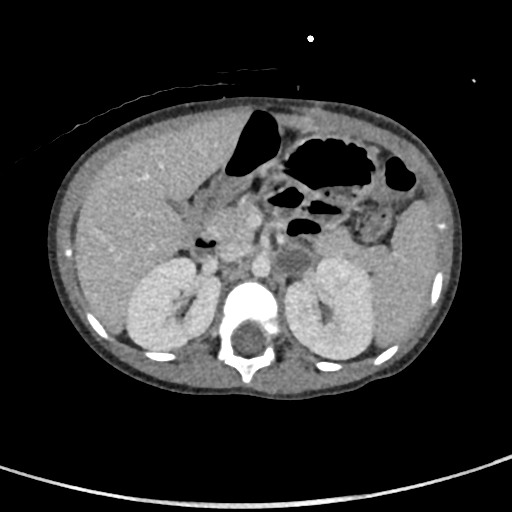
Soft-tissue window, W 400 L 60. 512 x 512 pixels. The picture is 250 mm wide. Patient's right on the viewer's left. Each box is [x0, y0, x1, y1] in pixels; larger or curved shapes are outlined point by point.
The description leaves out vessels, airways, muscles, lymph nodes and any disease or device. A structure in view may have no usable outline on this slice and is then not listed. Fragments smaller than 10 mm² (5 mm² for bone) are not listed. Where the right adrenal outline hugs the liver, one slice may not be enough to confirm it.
Transverse CT slice, boy aged 3, contrast given.
Outlined structures:
- Spinal canal: [233, 322, 265, 354]
- Liver: outline 242,109 250,111 229,153 216,170 186,200 172,195 162,199 185,227 185,243 137,281 125,308 125,331 121,335 112,335 88,303 76,263 76,226 92,178 113,154 131,142 205,116; outline 275,113 302,114 310,116 337,126 345,130 347,134 315,132 289,126 279,121
- Gallbladder: [164, 196, 187, 217]
- Spleen: outline 419,200 431,209 437,233 429,299 420,322 409,335 390,345 380,346 374,341 370,281 392,249 392,236 398,220 412,203
- Stomach: outline 318,135 349,138 373,152 377,159 377,178 365,199 354,203 327,199 307,191 277,171 279,160 293,144
- Pancreas: [211, 202, 258, 241]
- Duodenum: [190, 228, 220, 261]
- Small intestine: outline 295,214 333,226 345,226 349,229 350,235 355,242 364,246 384,243 388,246 389,251 378,267 368,272 335,250 315,251 304,244 288,243 283,238 284,226 288,219
- Large intestine: outline 256,109 268,110 277,121 282,135 280,151 250,185 212,215 209,225 194,234 185,249 189,232 182,220 189,212 188,206 193,202 195,194 210,184 232,151 247,118; outline 279,177 289,180 318,198 342,203 344,205 342,215 335,222 327,223 300,213 293,213 282,217 264,210 261,200 262,192 271,181; outline 394,154 406,160 416,173 418,183 413,193 393,215 387,232 379,239 366,243 360,236 364,216 375,205 372,193 378,182 380,163 384,158
- Right kidney: outline 178,257 192,260 196,275 174,299 174,314 177,317 183,315 200,284 208,276 214,275 220,281 220,290 212,321 202,333 176,349 147,349 137,344 128,333 128,305 136,286 149,271
- Left kidney: outline 324,257 338,258 357,266 366,274 369,283 371,341 363,351 347,359 316,353 305,346 288,325 285,309 287,288 293,282 312,275
- Skeleton: [66, 250, 70, 255]; [89, 316, 105, 335]; [148, 352, 172, 361]; outline 246,282 254,282 265,288 276,304 276,312 272,319 276,330 273,333 266,330 257,320 250,318 240,322 231,332 230,344 236,356 246,359 255,358 268,349 273,353 271,361 258,368 247,381 243,379 236,368 220,358 222,346 220,326 224,317 226,299 232,290; [318, 362, 338, 371]; [376, 347, 396, 363]; [432, 275, 441, 300]; [438, 224, 444, 228]
- Outer skin contour: outline 230,94 335,100 378,112 410,130 441,167 453,191 461,220 459,279 439,328 423,350 400,371 350,391 308,399 178,393 135,379 112,366 72,324 54,287 46,245 52,204 70,167 107,132 141,114 172,104